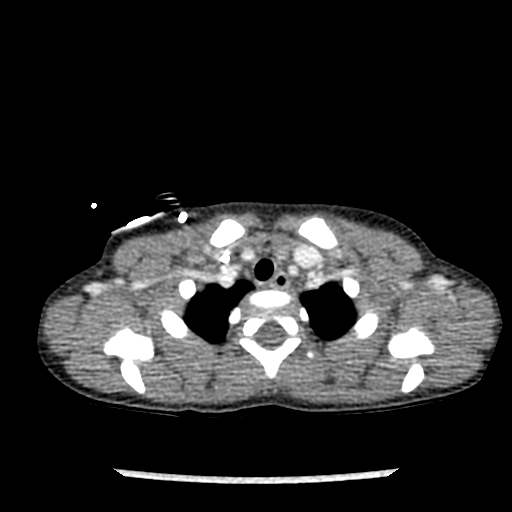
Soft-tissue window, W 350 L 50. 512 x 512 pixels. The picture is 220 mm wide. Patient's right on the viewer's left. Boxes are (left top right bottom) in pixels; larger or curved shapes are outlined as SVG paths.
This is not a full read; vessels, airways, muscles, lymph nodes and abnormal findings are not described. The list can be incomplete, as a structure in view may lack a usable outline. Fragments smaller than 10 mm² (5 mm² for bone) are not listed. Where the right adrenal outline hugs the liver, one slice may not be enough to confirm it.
Axial CT, boy under 2 years old, contrast-enhanced.
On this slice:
[{"structure": "spinal canal", "location": ["(258 324 284 347)"]},
{"structure": "right lung", "location": ["outline M239 282L248 283L249 288L229 310L226 318V328L220 339L216 341L206 339L187 323L186 316L195 296L203 293L212 285L228 290Z"]},
{"structure": "left lung", "location": ["outline M327 284H332L343 292L348 299L354 314L351 324L342 333L332 338L324 337L316 331L312 325L308 310L302 301V296L304 294L318 290Z"]},
{"structure": "esophagus", "location": ["(272 270 291 289)"]},
{"structure": "skeleton", "location": ["outline M125 328H128L135 334L147 337L151 341L153 355L147 360L138 359L133 361L139 371L144 386L143 392H139L132 387L121 374L120 367L124 359L115 354H107L104 351L105 344L117 332Z", "(161 310 186 337)", "(179 280 195 298)", "outline M226 219H231L237 222L244 229L243 232L227 243L220 245L212 244L210 242V239L213 233Z", "(230 308 240 323)", "outline M242 338H248L254 341L260 347L269 351H273L280 347L288 338H298L300 341L293 350L280 362L274 376L270 377L267 375L264 366L260 361L243 347L239 342Z", "(243 318 264 336)", "outline M269 290L284 292L290 298L287 303L273 307H261L251 302L250 298L252 295L258 292Z", "(274 316 298 335)", "outline M315 217L322 219L333 234L336 240V244L334 246L328 248L324 245L319 244L316 241H313L301 231H299L300 226L304 222Z", "(300 308 307 320)", "(343 277 359 297)", "(355 313 377 338)", "outline M411 328H416L426 336L433 346V351L431 353L418 354L412 357H394L389 349V344L392 338L398 334L408 331Z", "(402 364 423 392)"]},
{"structure": "outer skin contour", "location": ["outline M234 201L356 206L380 212L406 225L434 252L477 277L493 294L499 309V330L481 374L465 390L447 399L379 412L313 415L280 408H260L222 414H154L97 403L65 386L48 370L37 342L42 309L62 283L96 259L119 228L174 204Z"]}]